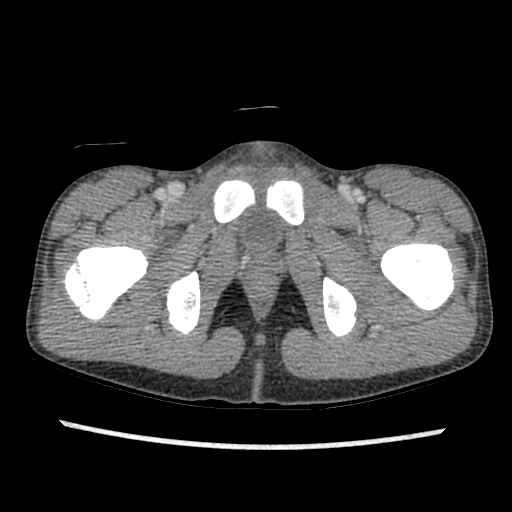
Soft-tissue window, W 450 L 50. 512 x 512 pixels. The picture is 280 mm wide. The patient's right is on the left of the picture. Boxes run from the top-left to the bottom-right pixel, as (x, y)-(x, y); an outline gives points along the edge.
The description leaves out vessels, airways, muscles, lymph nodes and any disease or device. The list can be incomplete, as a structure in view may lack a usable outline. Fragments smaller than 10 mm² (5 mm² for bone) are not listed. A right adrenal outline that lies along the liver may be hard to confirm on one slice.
Transverse CT slice, male, 7 years old, with intravenous contrast.
Anatomy:
- Urinary bladder: (240, 204)-(282, 253)
- Rectum: (249, 275)-(274, 313)
- Right proximal femur: outline (100, 247) (132, 248) (144, 257) (146, 268) (139, 278) (112, 301) (101, 317) (93, 319) (86, 316) (70, 296) (66, 286) (66, 276) (83, 250)
- Left proximal femur: outline (406, 244) (436, 245) (443, 248) (449, 256) (453, 270) (453, 286) (446, 299) (435, 308) (425, 309) (417, 305) (383, 271) (384, 255) (392, 248)
- Other bones: (167, 272)-(200, 334); (214, 180)-(254, 222); (267, 180)-(303, 224); (322, 278)-(356, 336)
- Skin surface: outline (258, 140) (289, 144) (334, 168) (373, 164) (418, 166) (441, 174) (457, 186) (477, 216) (487, 254) (492, 329) (479, 358) (454, 373) (375, 397) (344, 403) (282, 406) (180, 401) (150, 395) (62, 367) (32, 348) (26, 332) (26, 313) (38, 243) (50, 209) (71, 183) (89, 172) (109, 166) (190, 168) (230, 146)